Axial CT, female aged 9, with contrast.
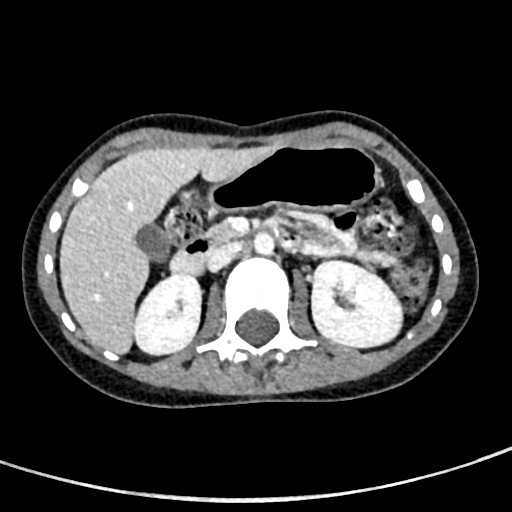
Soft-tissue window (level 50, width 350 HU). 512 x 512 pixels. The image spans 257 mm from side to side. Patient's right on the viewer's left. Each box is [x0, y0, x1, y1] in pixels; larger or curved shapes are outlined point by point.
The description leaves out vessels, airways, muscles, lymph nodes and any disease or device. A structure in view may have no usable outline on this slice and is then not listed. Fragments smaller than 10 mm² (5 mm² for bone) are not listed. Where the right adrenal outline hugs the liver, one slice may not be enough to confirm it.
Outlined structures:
- Spinal canal: [236, 310, 278, 346]
- Liver: outline 268,145 273,148 233,175 209,181 201,173 197,174 168,197 154,219 142,223 135,230 133,242 147,259 149,272 134,303 131,345 125,353 117,354 92,340 66,299 60,256 72,210 94,181 116,162 144,150 237,149; about 42.5 cm² on this slice
- Gallbladder: [134, 222, 170, 262]; about 2.6 cm² on this slice
- Stomach: outline 292,145 341,145 366,151 378,172 375,190 359,204 331,212 286,205 225,212 208,202 207,191 212,184 238,174 273,150; about 22.3 cm² on this slice
- Pancreas: [216, 220, 237, 241]
- Duodenum: outline 215,223 216,225 214,234 221,244 209,255 204,273 200,276 194,276 190,273 172,274 170,272 169,262 175,252 204,234; [278, 234, 293, 251]; about 4.1 cm² on this slice
- Small intestine: outline 277,206 326,214 344,212 359,206 363,211 356,231 359,243 366,250 390,255 394,261 386,267 377,267 356,257 315,257 300,254 290,236 281,231 278,226 274,214 274,208; about 10.1 cm² on this slice
- Large intestine: [164, 188, 204, 248]; outline 377,196 389,197 394,207 411,224 415,246 410,257 413,260 424,256 432,263 432,275 425,303 412,314 405,311 403,302 381,274 381,270 390,267 396,259 387,252 364,247 358,238 366,207; about 15.7 cm² on this slice
- Right kidney: outline 182,274 192,276 199,286 200,312 197,330 191,340 176,351 166,354 147,353 138,346 134,336 138,310 148,292 157,283 167,277; about 10.6 cm² on this slice
- Left kidney: outline 332,260 351,262 366,268 398,298 402,306 402,321 391,341 359,347 331,340 319,331 311,310 313,277 320,264; about 16.0 cm² on this slice
- Skeleton: [44, 254, 52, 273]; [49, 212, 61, 231]; [62, 313, 74, 330]; [72, 179, 88, 195]; [104, 351, 117, 360]; outline 251,258 270,260 282,270 288,285 289,329 297,338 315,341 315,345 303,345 286,352 271,348 261,354 237,348 236,351 245,354 246,358 236,362 227,357 221,359 214,349 201,352 196,349 213,342 223,333 227,317 225,289 229,275 241,262 with a hole 252,307 269,310 280,323 279,332 259,349 245,342 234,331 236,320; [407, 180, 424, 202]; [431, 215, 443, 232]; [431, 300, 441, 315]; [442, 255, 451, 273]
- Outer skin contour: outline 319,110 352,112 386,127 436,176 467,224 477,256 477,296 465,325 440,356 409,381 365,397 341,401 259,402 186,408 151,407 122,401 93,388 70,371 34,327 22,288 22,249 28,224 46,191 69,163 103,132 137,116 186,113 236,123 254,123